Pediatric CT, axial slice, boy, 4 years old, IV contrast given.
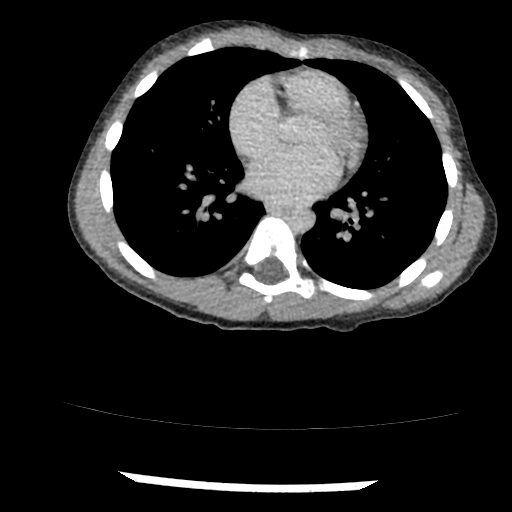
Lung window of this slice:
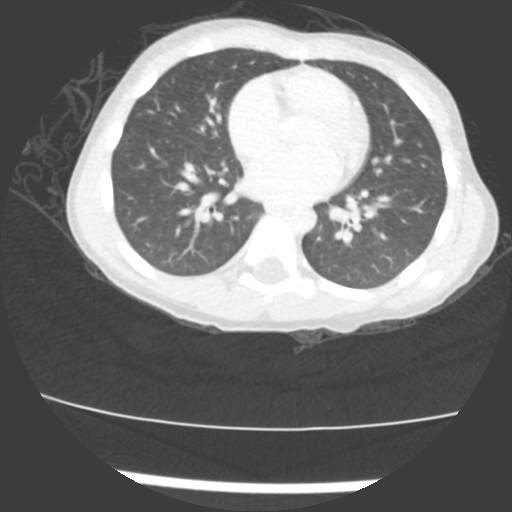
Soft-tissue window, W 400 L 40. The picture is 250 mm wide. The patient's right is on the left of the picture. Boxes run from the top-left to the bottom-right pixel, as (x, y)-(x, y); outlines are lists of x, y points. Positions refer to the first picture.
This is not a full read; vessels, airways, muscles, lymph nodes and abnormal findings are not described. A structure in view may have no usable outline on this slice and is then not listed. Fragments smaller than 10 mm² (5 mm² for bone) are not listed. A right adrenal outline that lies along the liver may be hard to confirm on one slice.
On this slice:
[{"structure": "spinal canal", "location": ["outline (267, 258) (276, 258) (281, 262) (283, 266) (285, 273) (284, 277) (280, 282) (276, 284) (262, 283) (258, 280) (256, 276) (256, 274) (261, 270) (261, 263)"]},
{"structure": "right lung", "location": ["outline (223, 48) (249, 50) (249, 80) (235, 94) (227, 115) (229, 139) (243, 176) (223, 198) (227, 204) (232, 204) (240, 196) (249, 200) (249, 236) (230, 259) (213, 271) (202, 275) (173, 275) (151, 265) (122, 232) (114, 213) (110, 170) (112, 153) (134, 103) (169, 68) (185, 58) with a hole (186, 163) (194, 167) (198, 178) (196, 182) (190, 182) (181, 173) with a hole (206, 193) (218, 195) (209, 210) (215, 209) (223, 217) (220, 220) (211, 218) (196, 227) (194, 210)"]},
{"structure": "left lung", "location": ["outline (264, 52) (272, 52) (283, 58) (291, 58) (293, 60) (296, 60) (299, 63) (287, 69) (280, 69) (277, 71) (272, 71) (270, 73) (264, 73) (262, 71) (262, 54)", "outline (319, 58) (357, 62) (389, 77) (428, 120) (441, 150) (447, 196) (431, 240) (392, 279) (376, 287) (362, 289) (335, 283) (317, 273) (302, 252) (302, 237) (316, 223) (314, 205) (327, 202) (349, 183) (364, 162) (370, 140) (366, 115) (355, 93) (335, 75) (307, 63) with a hole (348, 195) (358, 202) (362, 227) (358, 232) (352, 232) (352, 239) (347, 244) (335, 237) (343, 226) (329, 217) (329, 208) (332, 205) (344, 208) with a hole (364, 205) (376, 208) (371, 218) (363, 215)"]},
{"structure": "heart", "location": ["outline (300, 66) (340, 82) (356, 99) (367, 132) (365, 151) (352, 176) (334, 192) (306, 207) (269, 203) (254, 196) (230, 134) (232, 107) (246, 85) (261, 77)"]},
{"structure": "esophagus", "location": ["(265, 204)-(288, 215)"]},
{"structure": "bones", "location": ["outline (103, 171) (105, 171) (109, 175) (111, 181) (112, 203) (108, 211) (103, 206) (99, 191) (99, 180)", "(105, 121)-(121, 149)", "outline (120, 242) (127, 245) (151, 268) (154, 276) (153, 277) (148, 277) (140, 273) (124, 257) (118, 246)", "(134, 72)-(156, 96)", "(188, 39)-(213, 54)", "outline (268, 217) (279, 218) (289, 228) (294, 242) (297, 273) (302, 280) (310, 280) (313, 285) (313, 292) (309, 297) (304, 297) (294, 291) (286, 291) (272, 295) (271, 300) (266, 301) (264, 294) (240, 282) (241, 276) (245, 273) (250, 274) (256, 281) (266, 285) (278, 284) (290, 276) (283, 262) (275, 254) (276, 247) (274, 245) (270, 248) (269, 255) (258, 262) (250, 264) (246, 261) (254, 234) (259, 224)", "(299, 48)-(306, 56)", "outline (323, 281) (327, 281) (346, 288) (362, 290) (369, 293) (371, 296) (364, 300) (343, 298) (325, 289) (322, 289) (321, 286)", "outline (401, 80) (409, 84) (424, 99) (430, 109) (432, 115) (431, 117) (426, 115) (416, 104) (402, 86) (400, 82)", "(400, 259)-(425, 286)", "(422, 271)-(442, 287)", "(436, 210)-(452, 244)", "(442, 153)-(457, 186)"]},
{"structure": "skin surface", "location": ["outline (217, 20) (249, 20) (295, 32) (343, 34) (372, 40) (405, 54) (437, 79) (455, 106) (471, 160) (496, 214) (493, 245) (465, 282) (420, 313) (374, 321) (353, 329) (237, 330) (174, 315) (126, 291) (100, 269) (78, 243) (68, 216) (70, 184) (92, 128) (120, 82) (149, 48) (180, 30)"]}]